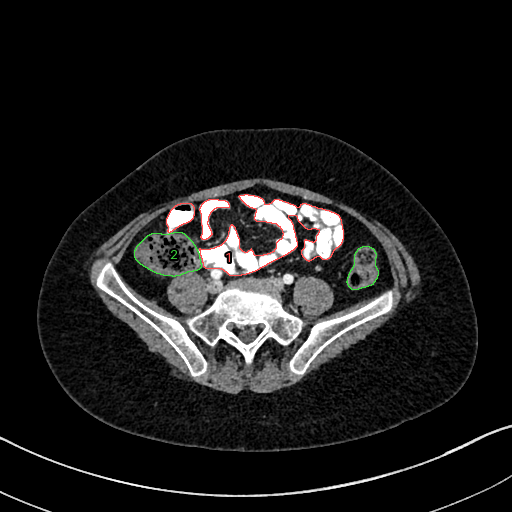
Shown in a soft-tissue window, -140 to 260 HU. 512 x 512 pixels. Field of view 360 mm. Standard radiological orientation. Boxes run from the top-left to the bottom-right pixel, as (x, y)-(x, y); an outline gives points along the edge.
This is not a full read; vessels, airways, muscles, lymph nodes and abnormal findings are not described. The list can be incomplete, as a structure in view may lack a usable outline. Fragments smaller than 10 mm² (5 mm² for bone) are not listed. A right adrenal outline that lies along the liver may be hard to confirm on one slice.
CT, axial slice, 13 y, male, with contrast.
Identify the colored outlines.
1: small intestine
2: large intestine
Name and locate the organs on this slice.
Large intestine: outline (173, 232) (182, 232) (193, 242) (199, 253) (201, 263) (199, 269) (175, 276) (163, 275) (148, 269) (135, 259) (134, 250) (147, 235) (151, 233) (168, 234); outline (362, 246) (369, 246) (374, 249) (376, 253) (375, 265) (378, 270) (378, 275) (373, 284) (358, 289) (351, 289) (346, 282) (347, 277) (354, 264) (354, 254) (357, 249)
Small intestine: outline (180, 203) (191, 203) (193, 205) (193, 218) (190, 221) (168, 232) (166, 218) (170, 210) (175, 205); outline (244, 194) (258, 196) (265, 204) (279, 199) (297, 207) (306, 203) (338, 214) (343, 229) (341, 244) (327, 259) (317, 256) (306, 260) (301, 254) (304, 240) (313, 242) (319, 230) (307, 229) (295, 215) (289, 215) (297, 246) (287, 254) (241, 275) (229, 275) (220, 268) (205, 268) (199, 248) (209, 249) (220, 245) (226, 239) (231, 224) (239, 238) (239, 247) (245, 252) (251, 248) (255, 255) (273, 251) (276, 242) (282, 237) (282, 230) (275, 223) (254, 219) (256, 210) (246, 205) (238, 196); outline (208, 199) (225, 200) (228, 202) (229, 207) (217, 207) (210, 213) (207, 223) (212, 234) (208, 238) (202, 239) (200, 237) (202, 233) (202, 226) (199, 208) (201, 204)
Bones: outline (107, 264) (111, 265) (121, 282) (138, 301) (151, 310) (171, 318) (180, 324) (206, 363) (206, 368) (202, 373) (193, 375) (175, 348) (155, 328) (97, 285) (98, 277); outline (229, 289) (265, 294) (275, 299) (285, 312) (301, 321) (301, 328) (286, 344) (280, 343) (271, 336) (267, 337) (249, 362) (234, 345) (221, 337) (212, 345) (208, 343) (193, 331) (188, 323) (209, 309) (219, 295) with a hole (230, 321) (239, 324) (261, 322) (265, 328) (255, 340) (244, 344) (226, 329) (225, 326); outline (390, 292) (391, 307) (386, 312) (360, 323) (337, 336) (313, 358) (303, 373) (296, 373) (291, 370) (291, 360) (307, 340) (312, 328) (316, 324) (358, 310)
Skin surface: outline (240, 128) (301, 128) (342, 140) (390, 172) (442, 229) (467, 279) (477, 322) (477, 350) (467, 379) (440, 407) (385, 433) (334, 447) (277, 454) (269, 451) (219, 451) (161, 443) (114, 429) (82, 409) (61, 387) (44, 357) (36, 314) (44, 274) (69, 226) (95, 200) (165, 147) (203, 132)